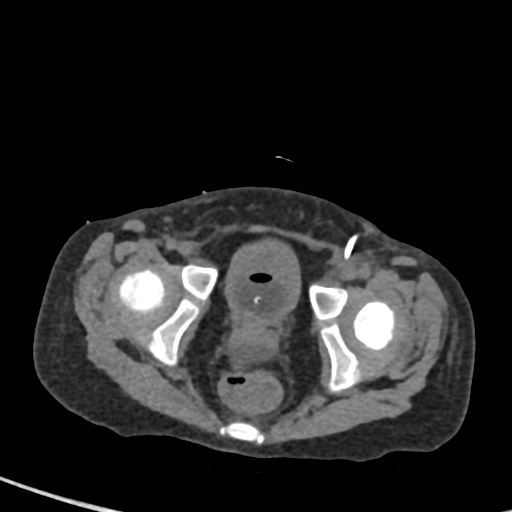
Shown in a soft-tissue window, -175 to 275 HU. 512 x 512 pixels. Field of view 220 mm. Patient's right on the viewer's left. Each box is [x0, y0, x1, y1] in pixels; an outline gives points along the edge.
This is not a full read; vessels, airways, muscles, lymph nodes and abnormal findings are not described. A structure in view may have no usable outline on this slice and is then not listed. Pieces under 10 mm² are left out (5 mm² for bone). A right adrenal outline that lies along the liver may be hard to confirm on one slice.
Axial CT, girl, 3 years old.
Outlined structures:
- Bladder: outline 261,238 277,239 291,248 299,265 300,287 293,310 272,322 253,325 238,319 231,312 225,297 224,283 236,252 247,243
- Rectum: [218, 369, 284, 416]
- Uterus with cervix: [229, 327, 276, 347]
- Head of the right femur: [120, 268, 167, 317]
- Head of the left femur: [352, 300, 395, 350]
- Remaining bones: outline 185,299 197,308 197,313 179,338 175,354 175,362 169,364 158,358 149,347 154,338 153,333 155,330 175,313 181,302; [182, 266, 216, 299]; [221, 423, 263, 442]; [310, 285, 347, 319]; outline 334,324 338,328 343,343 354,355 357,361 355,368 358,373 357,378 351,385 338,390 333,390 330,387 330,382 332,379 332,363 328,348 322,336 322,330
- Body surface (skin): outline 244,186 283,188 328,200 429,254 453,275 471,309 475,353 467,409 460,426 448,440 427,451 401,452 367,461 253,458 170,437 115,433 76,415 49,393 35,368 33,339 50,271 68,239 95,220 208,191